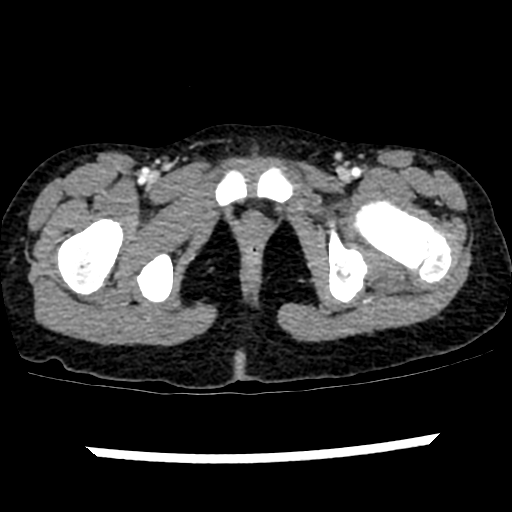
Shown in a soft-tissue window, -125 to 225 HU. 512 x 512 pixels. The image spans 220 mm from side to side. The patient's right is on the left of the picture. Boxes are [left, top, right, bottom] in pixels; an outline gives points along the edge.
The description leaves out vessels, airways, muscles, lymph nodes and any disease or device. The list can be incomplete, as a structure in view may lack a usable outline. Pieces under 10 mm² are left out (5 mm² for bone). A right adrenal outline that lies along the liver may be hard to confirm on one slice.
Transverse CT slice, girl aged 3, with intravenous contrast.
Structures:
Rectum: [245, 242, 260, 267]. Right proximal femur: outline 100,220 111,220 117,223 121,230 121,243 101,284 91,292 81,293 73,289 64,279 59,266 59,250 68,239. Left proximal femur at outline 375,201 388,202 427,223 436,234 443,237 449,248 450,263 440,278 430,282 420,275 425,258 414,268 409,267 364,237 358,228 356,214 363,205. Other bones: [137, 254, 172, 301]; [215, 171, 246, 205]; [257, 168, 292, 202]; [329, 231, 367, 301]. The skin surface is at outline 220,124 284,125 347,141 413,146 436,152 459,164 484,190 510,242 511,272 507,298 510,303 500,319 473,342 445,355 365,375 297,383 244,383 213,389 187,389 97,379 27,357 16,342 1,304 4,299 0,271 1,214 26,178 46,159 73,146 90,143 159,145.